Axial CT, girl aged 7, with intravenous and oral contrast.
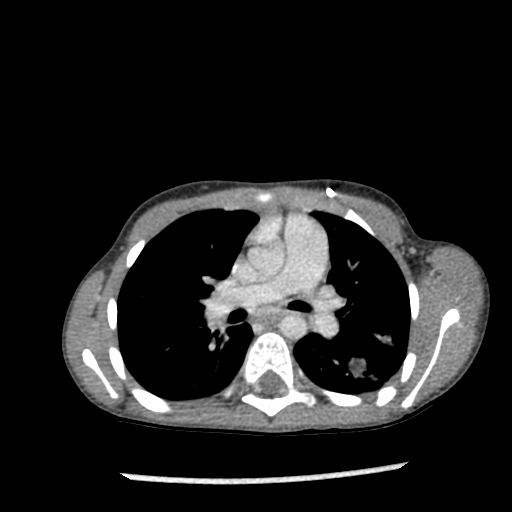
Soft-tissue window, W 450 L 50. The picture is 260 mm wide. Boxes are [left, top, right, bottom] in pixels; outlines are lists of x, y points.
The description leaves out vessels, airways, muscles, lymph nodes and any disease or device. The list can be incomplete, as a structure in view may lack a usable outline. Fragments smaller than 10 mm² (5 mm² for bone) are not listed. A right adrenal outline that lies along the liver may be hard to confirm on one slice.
Structures:
[{"structure": "spinal canal", "location": ["[259, 375, 282, 394]"]},
{"structure": "right lung", "location": ["outline 209,208 246,209 258,217 229,274 214,285 204,301 205,320 210,327 219,325 231,311 241,308 247,313 253,337 241,367 221,391 200,399 168,400 141,386 126,368 117,339 118,292 126,273 152,237 180,216"], "area": "50.1 cm²"},
{"structure": "left lung", "location": ["outline 325,214 357,225 377,241 399,269 407,289 409,324 405,353 399,366 385,378 369,371 368,361 362,355 352,355 345,362 344,376 366,380 374,386 372,388 365,386 351,391 321,385 306,373 294,354 296,345 307,336 317,335 332,342 340,333 342,320 354,305 347,293 340,292 328,280 332,269 330,238 320,217 with a hole 347,257 352,262 361,261 351,273 346,270 with a hole 372,331 390,333 396,345 393,348 384,346 371,334 with a hole 329,356 337,358 342,364 339,367 331,368"], "area": "27.7 cm²"},
{"structure": "heart", "location": ["outline 285,212 299,212 321,226 328,250 325,271 315,286 291,298 273,302 254,301 238,280 236,264 256,227 266,218"], "area": "16.7 cm²"},
{"structure": "esophagus", "location": ["[258, 312, 278, 325]"]},
{"structure": "bones", "location": ["outline 85,349 88,349 91,352 104,377 117,394 117,397 113,398 110,395 101,378 93,369 86,365 82,358 82,352", "[107, 299, 116, 329]", "[109, 347, 125, 379]", "[126, 240, 144, 266]", "outline 134,389 140,389 156,396 161,399 169,409 163,412 155,412 148,409 143,406 134,396 132,392", "outline 267,333 277,334 284,341 291,363 292,386 296,391 313,397 314,402 311,405 303,401 295,401 273,415 268,415 242,399 249,394 262,399 280,398 289,392 289,388 281,376 270,368 253,383 246,379 245,366 248,354 257,339", "[258, 194, 270, 201]", "[324, 391, 360, 406]", "outline 349,210 352,210 359,216 368,225 372,233 355,221 346,218 345,216", "[376, 386, 395, 406]", "[401, 353, 415, 381]", "outline 452,308 458,311 459,319 451,324 444,332 435,362 419,387 411,404 407,407 404,407 402,406 402,402 417,385 427,369 434,354 434,350 436,348 436,344 440,333 442,317 448,310", "[409, 284, 419, 318]"]},
{"structure": "skin surface", "location": ["outline 302,179 344,180 375,188 399,206 420,234 454,244 474,258 487,281 489,310 479,349 462,377 413,415 389,426 365,431 306,431 288,435 183,431 135,423 93,404 79,389 66,365 62,350 64,319 79,283 111,246 132,213 154,195 191,182"]}]